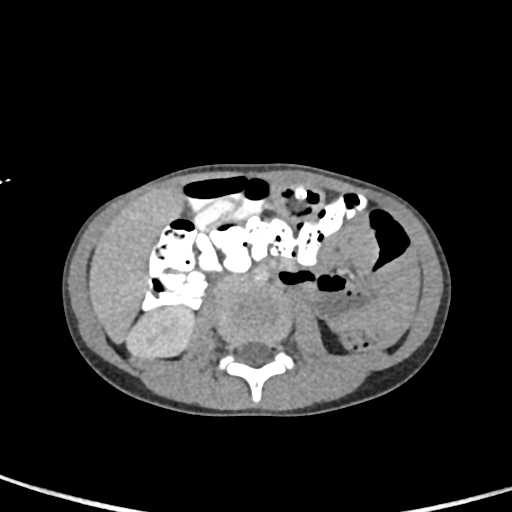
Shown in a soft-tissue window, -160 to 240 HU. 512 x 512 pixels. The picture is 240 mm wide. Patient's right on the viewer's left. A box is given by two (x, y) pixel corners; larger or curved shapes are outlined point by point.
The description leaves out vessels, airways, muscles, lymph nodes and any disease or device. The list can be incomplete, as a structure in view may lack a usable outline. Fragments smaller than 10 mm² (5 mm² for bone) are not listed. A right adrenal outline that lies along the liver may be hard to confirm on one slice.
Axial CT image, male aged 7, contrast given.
On this slice:
| Label | Position |
|---|---|
| Liver | outline (174, 186) (180, 189) (181, 206) (165, 223) (149, 249) (143, 295) (124, 338) (118, 343) (104, 329) (92, 304) (90, 274) (97, 246) (106, 228) (129, 203) (149, 191); 16.2 cm² |
| Stomach | outline (288, 182) (306, 184) (323, 192) (323, 200) (320, 207) (309, 217) (302, 220) (293, 221) (286, 219) (276, 210) (272, 199) (272, 186) (275, 184); 3.5 cm² |
| Small intestine | outline (237, 174) (259, 176) (269, 182) (270, 196) (263, 204) (261, 212) (251, 214) (243, 222) (227, 220) (207, 231) (198, 228) (193, 220) (193, 213) (184, 199) (182, 186) (193, 180); outline (374, 206) (388, 210) (404, 227) (411, 238) (419, 267) (414, 312) (407, 328) (394, 343) (387, 332) (378, 328) (354, 327) (333, 331) (304, 297) (282, 287) (275, 279) (276, 272) (281, 269) (314, 266) (324, 242) (359, 212); 33.9 cm² |
| Large intestine | outline (345, 192) (363, 195) (367, 205) (324, 239) (313, 265) (281, 255) (269, 255) (253, 261) (246, 271) (207, 272) (208, 284) (197, 309) (182, 303) (165, 303) (145, 311) (142, 309) (150, 252) (164, 227) (174, 218) (188, 218) (203, 233) (225, 222) (243, 225) (255, 215) (298, 223) (311, 218); outline (350, 329) (379, 330) (386, 333) (391, 339) (391, 342) (389, 345) (378, 349) (368, 351) (353, 351) (346, 348) (343, 345) (338, 334) (341, 331); 26.3 cm² |
| Right kidney | outline (168, 305) (185, 306) (194, 313) (193, 328) (183, 349) (178, 354) (168, 357) (146, 357) (132, 353) (128, 349) (126, 341) (133, 326) (145, 313); 6.2 cm² |
| Bones | outline (280, 353) (283, 353) (291, 359) (292, 366) (290, 368) (287, 367) (282, 373) (274, 374) (267, 378) (261, 386) (260, 398) (257, 401) (253, 399) (252, 389) (245, 378) (238, 375) (232, 375) (227, 371) (225, 367) (220, 367) (221, 361) (224, 358) (230, 356) (232, 357) (232, 360) (234, 362) (246, 365) (254, 369) (259, 369) (273, 362) (276, 356) |
| Skin surface | outline (274, 163) (320, 168) (372, 184) (407, 202) (427, 222) (443, 251) (450, 277) (445, 324) (428, 359) (410, 378) (387, 393) (340, 409) (295, 416) (184, 413) (137, 399) (102, 378) (84, 359) (72, 338) (62, 297) (66, 258) (84, 222) (116, 196) (174, 172) |